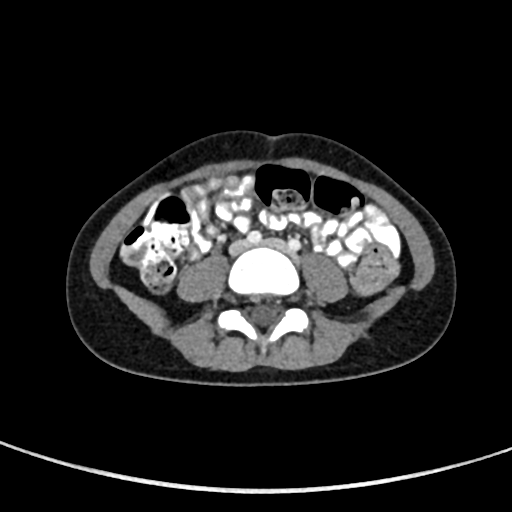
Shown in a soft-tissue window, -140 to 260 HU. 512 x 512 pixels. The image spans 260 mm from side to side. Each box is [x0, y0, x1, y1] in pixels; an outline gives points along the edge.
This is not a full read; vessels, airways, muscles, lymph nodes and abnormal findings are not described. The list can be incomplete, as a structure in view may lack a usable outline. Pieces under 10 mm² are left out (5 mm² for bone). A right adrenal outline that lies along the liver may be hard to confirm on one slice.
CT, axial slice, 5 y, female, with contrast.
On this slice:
Large bowel: outline 169,195 177,195 185,202 191,217 190,237 187,248 176,261 177,271 172,286 165,293 155,294 144,287 140,271 136,267 127,267 121,261 119,249 126,233 137,225 146,225 158,202; outline 267,162 305,168 313,174 324,174 351,181 362,190 365,203 362,209 343,218 331,216 313,207 284,211 270,209 260,202 253,190 254,171 259,165; [350, 244, 399, 296]; area 27.5 cm²
Small bowel: outline 247,174 251,174 251,188 248,195 252,202 247,212 250,218 247,233 243,235 228,221 220,218 213,209 210,209 209,219 219,228 213,245 199,259 189,261 186,254 192,240 193,217 181,190 209,178 241,177; outline 369,202 380,207 397,230 400,242 399,255 395,257 383,243 371,242 347,268 342,267 333,257 314,251 309,229 290,222 284,229 276,230 264,225 258,218 258,212 263,208 273,214 311,211 323,218 344,220 362,211; area 20.7 cm²
Bone: outline 228,310 237,310 240,313 240,315 253,328 256,335 255,339 250,338 242,331 237,329 226,329 220,326 218,319 223,312; outline 260,248 275,250 291,262 298,278 298,285 295,290 286,294 271,292 240,293 230,286 230,271 237,259 245,252; outline 292,308 297,308 305,313 308,321 306,327 301,331 287,331 275,340 271,341 269,338 275,327 281,321 285,313
Body surface (skin): outline 228,130 272,134 304,132 340,142 379,167 432,215 451,248 455,266 455,301 445,331 430,349 409,363 357,379 299,386 222,387 133,374 106,363 87,348 72,325 66,301 68,260 82,226 109,197 167,155 199,138